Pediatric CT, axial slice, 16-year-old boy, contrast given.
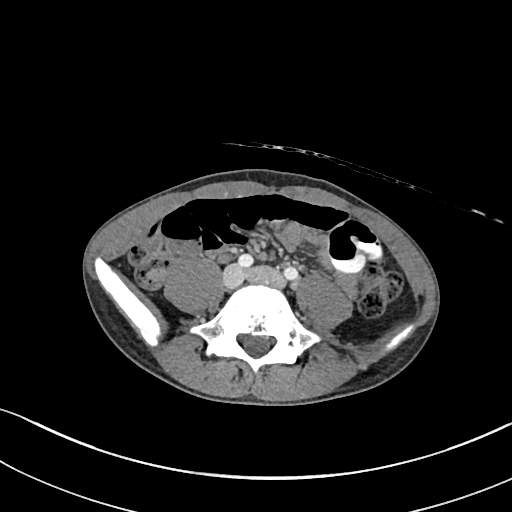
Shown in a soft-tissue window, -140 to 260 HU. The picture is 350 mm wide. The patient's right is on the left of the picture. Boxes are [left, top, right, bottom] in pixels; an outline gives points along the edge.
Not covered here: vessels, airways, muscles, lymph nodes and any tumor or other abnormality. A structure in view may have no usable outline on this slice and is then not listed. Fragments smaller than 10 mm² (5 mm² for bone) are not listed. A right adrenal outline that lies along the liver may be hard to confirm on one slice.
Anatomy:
Large intestine: outline 155,223 158,225 157,230 145,240 145,248 149,254 166,259 169,262 169,270 163,285 159,289 146,290 142,289 135,283 133,276 134,269 129,264 126,256 128,249 146,233 151,225; outline 370,260 377,262 386,271 399,271 404,277 403,289 400,295 386,305 386,309 382,315 375,318 367,318 363,316 357,307 362,271 364,266; 16.2 cm²
Small intestine: outline 265,192 278,192 343,209 377,235 383,246 382,262 369,258 363,264 354,300 326,273 309,248 261,260 240,245 230,245 210,257 165,257 151,253 147,247 147,241 159,229 160,219 188,200 232,198; 60.9 cm²
Bones: outline 98,258 109,267 155,318 159,327 159,333 156,336 157,342 154,345 146,341 140,329 100,281 95,267 95,262; outline 252,285 278,290 298,322 319,338 306,347 293,363 265,363 254,371 241,358 218,356 212,352 208,354 208,342 190,330 212,320 235,292 with a hole 248,332 253,335 272,335 277,343 266,355 254,359 235,340 238,333; outline 409,327 411,328 403,337 394,345 390,347 388,346 396,336
Skin surface: outline 247,168 293,172 331,182 385,214 423,251 437,280 439,308 425,344 399,373 365,391 314,403 226,403 192,395 157,378 131,361 106,335 90,306 82,273 84,251 94,233 123,209 158,192 208,174